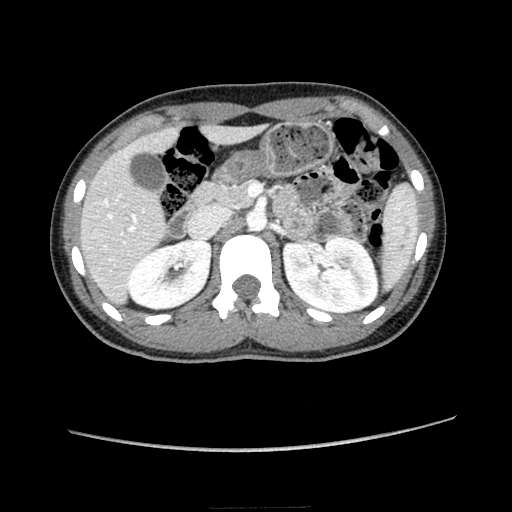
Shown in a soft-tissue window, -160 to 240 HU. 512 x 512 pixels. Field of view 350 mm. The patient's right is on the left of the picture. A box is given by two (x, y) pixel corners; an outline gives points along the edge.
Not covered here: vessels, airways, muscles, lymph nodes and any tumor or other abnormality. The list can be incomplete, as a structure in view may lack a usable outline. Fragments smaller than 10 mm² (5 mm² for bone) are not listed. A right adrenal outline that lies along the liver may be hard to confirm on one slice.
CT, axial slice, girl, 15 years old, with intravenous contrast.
Structures:
Spinal canal: outline (243, 275) (252, 275) (258, 280) (259, 289) (254, 295) (242, 296) (234, 290) (233, 285) (235, 281). Liver at outline (173, 127) (178, 128) (177, 134) (164, 151) (139, 149) (132, 152) (127, 160) (127, 174) (131, 182) (156, 196) (165, 232) (164, 238) (130, 269) (125, 284) (127, 301) (116, 303) (95, 281) (82, 252) (80, 222) (85, 197) (95, 175) (113, 154) (142, 136); outline (263, 124) (269, 124) (256, 135) (245, 140) (230, 144) (217, 143) (208, 138) (200, 129) (202, 126) (205, 125) (249, 127). The gallbladder is at outline (139, 151) (148, 151) (153, 153) (160, 160) (164, 168) (165, 182) (161, 189) (158, 191) (153, 192) (143, 189) (138, 186) (130, 176) (130, 158) (135, 152). Spleen at outline (402, 183) (409, 184) (415, 196) (417, 211) (416, 237) (403, 273) (388, 291) (382, 293) (384, 210) (391, 192). Stomach: outline (288, 122) (315, 122) (325, 127) (333, 143) (329, 157) (309, 169) (281, 178) (263, 176) (235, 178) (226, 173) (224, 164) (229, 157) (240, 151) (256, 149) (262, 136) (271, 127). Pancreas: outline (246, 180) (256, 180) (252, 181) (247, 186) (247, 193) (251, 198) (252, 203) (246, 207) (234, 208) (217, 200) (206, 203) (199, 203) (192, 199) (194, 193) (205, 181) (209, 181) (222, 186) (236, 186). The duodenum is at outline (189, 203) (192, 203) (194, 206) (187, 219) (185, 234) (180, 239) (176, 239) (169, 232) (169, 222) (177, 212); (214, 166)-(233, 183). The small intestine is at outline (339, 154) (345, 157) (360, 177) (350, 194) (365, 215) (365, 240) (361, 242) (347, 236) (334, 236) (319, 241) (290, 233) (272, 213) (274, 196) (285, 184) (302, 174) (326, 166). Large intestine at outline (189, 123) (197, 125) (199, 132) (211, 145) (215, 159) (188, 201) (167, 215) (159, 199) (159, 194) (168, 180) (161, 155) (175, 142) (181, 127); outline (340, 116) (352, 116) (362, 120) (372, 134) (380, 136) (395, 149) (400, 159) (399, 167) (392, 173) (390, 188) (383, 203) (381, 244) (377, 248) (372, 247) (368, 242) (368, 217) (363, 206) (352, 195) (364, 176) (348, 160) (332, 130) (332, 122). The right kidney is at outline (185, 240) (204, 241) (210, 247) (207, 277) (200, 290) (183, 303) (167, 308) (150, 308) (136, 302) (127, 287) (132, 269) (155, 250). Left kidney: outline (334, 238) (347, 238) (357, 242) (372, 261) (377, 290) (372, 301) (360, 309) (347, 312) (320, 309) (300, 298) (288, 282) (283, 259) (287, 244) (298, 243) (320, 254) (326, 243). Bones: outline (74, 246) (79, 250) (82, 257) (84, 265) (84, 272) (82, 274) (75, 268) (72, 261) (71, 252); (73, 180)-(85, 202); (102, 303)-(121, 321); outline (160, 314) (167, 314) (170, 317) (164, 322) (157, 325) (149, 324) (145, 320) (149, 315); outline (239, 235) (258, 237) (268, 247) (272, 283) (279, 295) (276, 316) (255, 312) (252, 309) (252, 306) (260, 302) (257, 295) (261, 283) (255, 276) (248, 273) (242, 274) (232, 283) (232, 289) (237, 297) (233, 302) (233, 308) (224, 318) (220, 317) (213, 305) (221, 286) (219, 257) (222, 248) (228, 240); outline (308, 308) (322, 311) (328, 314) (331, 317) (331, 319) (326, 322) (321, 322) (313, 318) (307, 312); (363, 307)-(384, 323); (379, 126)-(387, 134); (411, 170)-(423, 190); outline (422, 233) (424, 233) (426, 236) (426, 247) (420, 258) (417, 260) (415, 258) (415, 247) (417, 240) (420, 234). Skin surface at outline (261, 82) (321, 82) (359, 90) (382, 104) (418, 142) (435, 171) (445, 207) (443, 258) (423, 307) (404, 331) (384, 345) (311, 363) (264, 358) (173, 363) (140, 357) (108, 345) (95, 336) (72, 310) (52, 266) (52, 210) (70, 164) (105, 125) (148, 98) (195, 86).